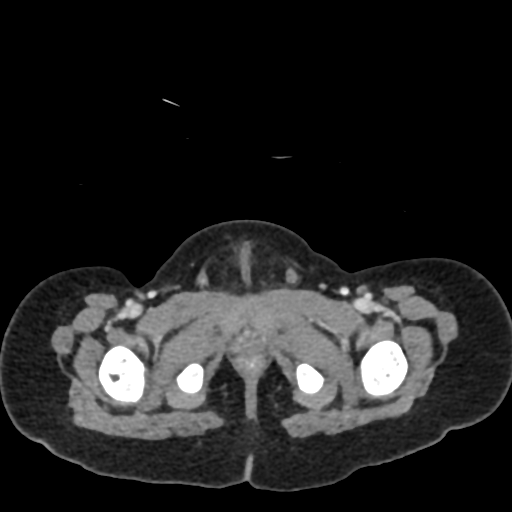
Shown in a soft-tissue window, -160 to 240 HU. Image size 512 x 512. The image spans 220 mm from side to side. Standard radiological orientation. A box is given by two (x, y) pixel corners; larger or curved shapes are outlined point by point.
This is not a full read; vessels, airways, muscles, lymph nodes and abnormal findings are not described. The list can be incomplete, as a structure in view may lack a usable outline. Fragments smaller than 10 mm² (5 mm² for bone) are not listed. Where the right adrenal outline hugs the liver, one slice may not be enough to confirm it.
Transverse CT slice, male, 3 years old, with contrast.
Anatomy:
Right proximal femur: (99, 346)-(144, 402)
Rectum: (234, 354)-(267, 376)
Left proximal femur: (360, 340)-(407, 395)
Other bones: (177, 363)-(202, 393); (296, 363)-(323, 393)
Skin surface: outline (233, 220) (260, 220) (282, 226) (348, 268) (366, 268) (422, 257) (446, 258) (473, 268) (510, 304) (510, 396) (485, 418) (419, 451) (367, 467) (329, 485) (289, 493) (247, 486) (205, 488) (105, 477) (51, 453) (24, 435) (1, 411) (1, 329) (37, 284) (59, 272) (90, 266) (111, 268) (131, 278) (143, 279) (196, 232)